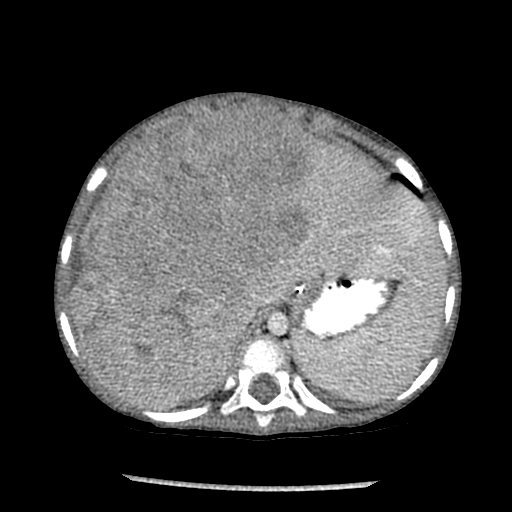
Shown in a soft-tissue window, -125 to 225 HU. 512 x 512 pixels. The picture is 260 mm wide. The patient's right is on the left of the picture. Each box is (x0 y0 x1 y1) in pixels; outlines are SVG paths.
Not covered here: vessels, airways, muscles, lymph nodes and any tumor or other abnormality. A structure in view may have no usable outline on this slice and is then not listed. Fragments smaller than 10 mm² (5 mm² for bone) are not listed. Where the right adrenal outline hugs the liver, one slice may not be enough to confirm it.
CT, axial slice, 3-year-old male, IV and oral contrast given.
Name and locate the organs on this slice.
| Label | Position |
|---|---|
| Liver | outline M238 104L284 112L330 132L366 156L424 203L437 230L445 266L441 322L429 352L426 351L428 332L422 305L392 276L335 273L310 282L296 281L288 292L262 310L247 326L221 383L194 399L167 404L139 399L116 384L87 354L74 327L71 284L84 226L113 170L131 149L153 134L192 116Z |
| Spinal canal | outline M257 373H268L272 374L277 378L279 383V391L271 401H260L255 399L251 395L249 390V383L251 378Z |
| Esophagus | (291 284 312 301) |
| Spleen | outline M399 292H405L411 299L422 336L421 361L411 382L395 395L360 403L341 402L318 391L296 364L291 347L293 329L297 327L321 342L344 338L385 313Z |
| Stomach | outline M339 275L390 279L394 282V287L386 303L366 322L341 335L320 338L304 329L300 323V315L321 288Z |
| Bones | (60 314 77 353); (61 236 71 262); (88 168 106 189); outline M191 409H205V411L195 417L173 422L158 420L148 414L149 412L171 413Z; outline M260 340L265 344L267 349L271 347L276 354V359L280 361L275 366L274 371L285 372L287 374L289 380L287 387L296 402L304 409L303 414L298 415L286 405L268 410H256L247 405H241L230 413L222 412V406L233 396L240 385V370L250 367L244 362L249 347Z with a hole M261 371L274 374L279 380L281 389V392L264 406L247 392L251 377Z; (228 379 233 385); (257 415 272 425); outline M296 377H298L305 388L316 399L327 406L330 409V411H322L306 405L303 402L299 392L294 386V381Z; (396 159 421 186); outline M434 359L437 361V363L428 378L411 393L405 397L398 399L400 395L412 386L415 380L428 364Z; (439 221 451 252); (445 287 454 321) |
| Skin surface | outline M233 91L268 94L320 106L381 134L411 158L447 214L456 239L461 269L460 307L453 341L445 362L429 386L410 403L386 417L356 427L275 435L162 428L122 415L105 405L83 383L64 351L54 314L55 264L66 221L89 171L119 136L144 118L183 100Z |